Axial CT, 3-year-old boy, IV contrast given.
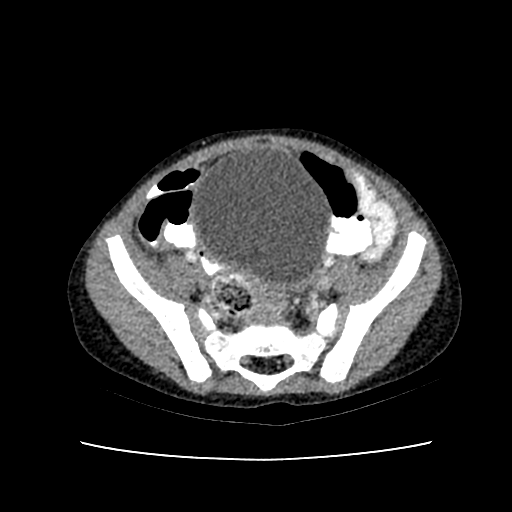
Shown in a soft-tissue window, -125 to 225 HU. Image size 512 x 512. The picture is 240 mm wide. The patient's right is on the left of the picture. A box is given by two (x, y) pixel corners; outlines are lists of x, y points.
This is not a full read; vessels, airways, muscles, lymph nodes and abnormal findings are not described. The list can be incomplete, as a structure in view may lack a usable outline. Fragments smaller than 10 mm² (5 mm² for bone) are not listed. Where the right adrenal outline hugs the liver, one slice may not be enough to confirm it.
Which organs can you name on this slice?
Small intestine, large intestine and urinary bladder.
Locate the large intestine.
Outline (227, 272) (239, 272) (260, 284) (283, 292) (288, 297) (287, 307) (280, 313) (262, 310) (255, 311) (248, 317) (240, 320) (225, 318) (214, 303) (211, 288) (213, 280) (220, 274); 5.7 cm².
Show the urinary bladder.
Outline (255, 143) (271, 143) (286, 148) (319, 188) (331, 212) (321, 262) (308, 279) (295, 286) (266, 283) (220, 261) (202, 244) (194, 224) (194, 198) (207, 169) (222, 156); 32.9 cm².
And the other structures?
Small intestine: outline (178, 166) (205, 168) (194, 189) (190, 208) (191, 222) (205, 251) (229, 270) (208, 276) (193, 250) (169, 249) (151, 253) (136, 237) (134, 221) (144, 197) (158, 178); outline (306, 146) (357, 169) (395, 210) (397, 232) (389, 250) (379, 262) (365, 266) (352, 254) (327, 253) (333, 212) (323, 191) (297, 158) (297, 152); 24.6 cm²
Bones: outline (116, 235) (121, 238) (133, 265) (150, 288) (160, 297) (183, 305) (190, 331) (211, 371) (203, 381) (198, 382) (190, 378) (172, 342) (155, 316) (119, 280) (106, 241) (107, 238); outline (331, 304) (335, 304) (337, 310) (334, 329) (330, 335) (322, 336) (325, 344) (309, 369) (294, 372) (267, 390) (261, 389) (238, 371) (222, 369) (216, 363) (205, 346) (206, 338) (213, 330) (207, 329) (198, 315) (200, 309) (204, 310) (212, 319) (215, 330) (225, 336) (237, 334) (250, 326) (283, 326) (296, 337) (302, 338) (313, 333) (320, 334) (316, 328) (318, 317) with a hole (283, 353) (289, 354) (294, 363) (278, 374) (259, 374) (243, 368) (238, 362) (239, 358) (246, 354) (267, 356); outline (412, 231) (426, 241) (416, 272) (407, 285) (372, 320) (345, 377) (339, 381) (327, 381) (321, 375) (321, 369) (327, 354) (342, 334) (350, 306) (369, 301) (386, 284) (403, 255) (408, 234)
Skin surface: outline (259, 128) (308, 130) (341, 142) (395, 177) (428, 215) (453, 261) (459, 281) (461, 308) (451, 340) (427, 365) (397, 381) (338, 401) (234, 409) (191, 403) (160, 393) (109, 369) (84, 348) (72, 321) (68, 282) (78, 253) (99, 222) (143, 176) (187, 144) (220, 132)